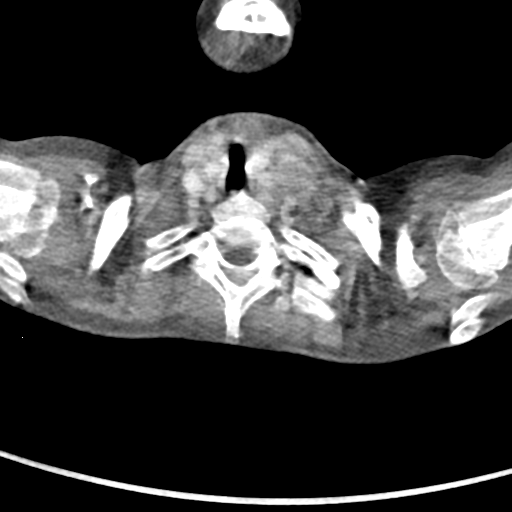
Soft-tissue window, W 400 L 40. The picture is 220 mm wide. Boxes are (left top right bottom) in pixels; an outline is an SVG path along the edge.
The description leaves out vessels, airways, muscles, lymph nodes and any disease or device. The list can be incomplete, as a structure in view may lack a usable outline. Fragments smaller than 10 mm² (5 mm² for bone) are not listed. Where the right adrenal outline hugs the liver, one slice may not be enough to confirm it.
CT, axial slice, female, 6 years old, with contrast.
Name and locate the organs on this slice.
Vertebral canal: outline M235 250H244L251 254L255 260V269L251 276L247 279L235 280L230 277L225 271L224 260L231 252Z
Bone: outline M1 160L31 170L37 175L40 184L50 182L55 187V215L45 230L42 244L28 255H21L8 240L1 239Z; (0 253 25 280); outline M122 197H127L129 199L126 226L103 262L99 266L94 267L92 265L94 249L104 214L113 202Z; outline M240 193L263 208L260 218L277 246L278 263L272 275L279 283L243 311L237 330L232 333L226 322L224 299L197 272V258L193 253L159 269L146 268L144 264L161 251H170L210 232L216 224V216L223 213L225 205Z with a hole M217 237L232 241L253 240L258 245L256 258L247 266H232L217 249Z; (148 228 186 248); outline M233 0L271 1L283 15L288 26V31L284 34L277 35L269 32H250L220 28L216 22L218 16L223 6L228 1Z; outline M285 229L294 231L314 242L336 261L334 273L339 282L330 295L323 300L333 314L329 319H324L305 311L293 298L294 290L297 287H301L307 280L318 282L319 279L307 263L290 258L281 248L287 242L283 233Z; outline M358 203L370 206L377 214L379 249L376 260H374L367 253L357 236L346 225L344 221L345 214L352 213L356 209V205Z; outline M403 231L407 234L411 243L413 259L423 273L422 279L411 286H408L404 283L397 269V245L400 234Z; outline M508 190L511 195V241L505 264L481 283L459 280L447 271L440 260L438 245L444 225L464 205Z; outline M477 296H481L483 299L479 306V310L476 316L477 322L473 334L468 338L458 342L452 341V331L450 323L454 313L467 301Z
Body surface (skin): outline M234 110L265 111L294 120L311 131L340 161L362 173L379 172L433 155L484 154L510 144V323L466 343L426 355L392 363L350 365L202 342L101 337L1 304V137L73 135L106 143L136 156L151 157L167 149L192 123Z; outline M206 0L301 1L295 42L281 60L262 71L241 74L222 69L206 56L196 36L198 3Z